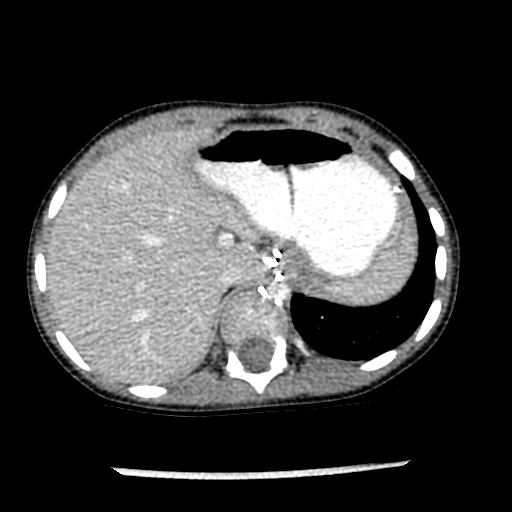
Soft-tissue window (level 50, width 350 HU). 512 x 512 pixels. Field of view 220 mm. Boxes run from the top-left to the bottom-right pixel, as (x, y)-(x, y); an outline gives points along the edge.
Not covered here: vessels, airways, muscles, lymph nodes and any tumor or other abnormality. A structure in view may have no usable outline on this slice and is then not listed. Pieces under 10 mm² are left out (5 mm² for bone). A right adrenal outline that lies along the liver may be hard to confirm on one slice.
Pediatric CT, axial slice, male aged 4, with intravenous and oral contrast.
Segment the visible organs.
| Label | Position |
|---|---|
| Liver | outline (179, 128) (208, 128) (213, 131) (191, 154) (191, 173) (197, 182) (228, 200) (246, 218) (263, 246) (261, 267) (255, 278) (240, 279) (221, 295) (209, 344) (190, 374) (170, 383) (122, 383) (104, 375) (83, 355) (51, 309) (48, 263) (53, 231) (70, 190) (98, 161) (130, 140) |
| Stomach | outline (282, 124) (311, 126) (341, 134) (367, 150) (389, 170) (396, 197) (393, 224) (382, 247) (362, 271) (350, 276) (320, 271) (298, 245) (260, 229) (232, 197) (195, 175) (193, 159) (196, 151) (231, 127) |
| Spinal canal | (238, 337)-(272, 370) |
| Esophagus | (282, 250)-(303, 278) |
| Left lung | outline (409, 189) (427, 214) (435, 243) (433, 288) (423, 317) (402, 341) (369, 357) (335, 357) (316, 349) (294, 323) (292, 299) (295, 295) (345, 308) (374, 308) (401, 294) (414, 275) (420, 256) (420, 231) |
| Bones | (35, 254)-(46, 291); (48, 185)-(66, 217); outline (58, 331) (60, 331) (66, 337) (89, 369) (84, 369) (80, 367) (65, 352) (57, 339) (56, 332); (130, 385)-(165, 397); outline (277, 336) (280, 336) (285, 343) (284, 356) (286, 365) (282, 368) (280, 372) (269, 380) (260, 392) (258, 392) (248, 381) (230, 375) (230, 372) (226, 368) (230, 352) (234, 353) (241, 364) (243, 370) (246, 373) (260, 374) (269, 371) (271, 369) (270, 362) (276, 346) (276, 341) (273, 337); (294, 338)-(307, 354); (361, 351)-(395, 370); (390, 151)-(414, 179); (416, 300)-(440, 340); (429, 208)-(444, 235); (435, 246)-(446, 279) |
| Skin surface | outline (176, 100) (333, 103) (373, 118) (407, 145) (429, 175) (449, 212) (459, 257) (451, 312) (438, 338) (419, 359) (388, 382) (356, 397) (204, 416) (151, 413) (107, 400) (88, 390) (61, 366) (37, 329) (28, 298) (27, 250) (38, 207) (63, 167) (105, 126) (136, 109) |